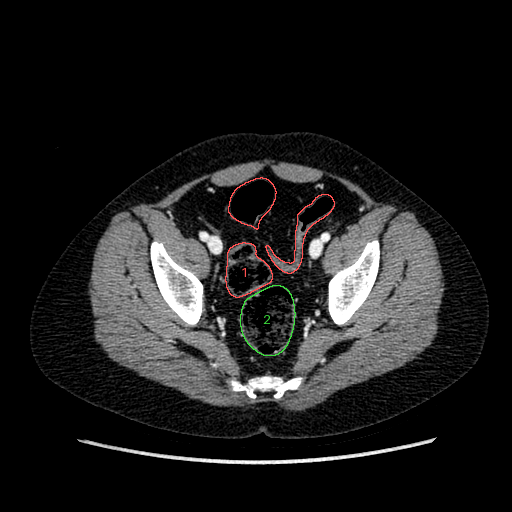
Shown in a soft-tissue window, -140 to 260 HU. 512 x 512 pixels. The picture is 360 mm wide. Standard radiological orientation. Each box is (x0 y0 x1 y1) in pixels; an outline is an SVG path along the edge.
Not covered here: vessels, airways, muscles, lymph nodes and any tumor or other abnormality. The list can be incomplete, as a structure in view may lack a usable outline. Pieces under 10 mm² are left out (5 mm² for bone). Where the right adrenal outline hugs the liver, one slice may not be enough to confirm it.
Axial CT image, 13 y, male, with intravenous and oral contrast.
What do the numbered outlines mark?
1: large intestine
2: rectum
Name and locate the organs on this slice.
Large intestine: outline M242 242L251 243L255 246L256 255L269 266L272 273V279L269 283L250 293L235 297L229 293L226 287L225 276L227 252L230 247Z; outline M260 177L268 179L273 184L276 193L273 204L261 218L258 228L256 229L233 218L228 212V206L230 197L237 187L245 182Z; outline M321 194L330 195L334 201V206L327 215L314 223L307 230L303 239L302 258L298 268L291 273L284 272L279 269L271 260L265 246L268 245L273 253L281 260L290 263L292 262L294 260L297 214L305 206L310 204L315 197Z
Rectum: outline M272 285L283 286L291 294L295 312L294 324L285 348L275 355H263L253 349L245 340L240 326V314L247 298Z
Bones: outline M153 242L161 243L167 254L180 267L192 273L202 285V311L196 323L189 324L185 322L163 298L152 266L150 250Z; outline M263 377H269L273 379L279 378L282 383H285L294 378L301 379L296 389H286L278 398L274 397V395L277 393L274 387H255L252 391L255 395L254 398L250 397L244 389L239 391L233 389V381L242 386L247 387L253 379H259Z; outline M374 240L379 245V260L373 285L367 297L351 317L344 323L337 324L328 309L329 283L338 272L352 265L361 255L366 244Z
Skin surface: outline M293 131L329 136L367 156L437 211L460 236L479 270L489 306L485 342L470 370L443 392L392 419L343 435L297 441L265 435L223 440L171 433L94 407L52 383L42 373L32 354L30 319L44 280L76 234L131 183L185 148L223 134Z